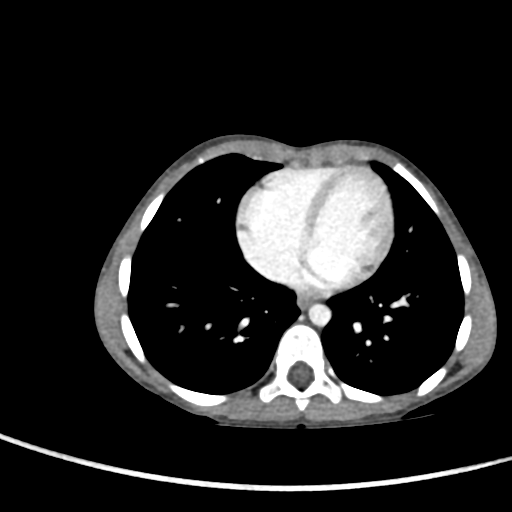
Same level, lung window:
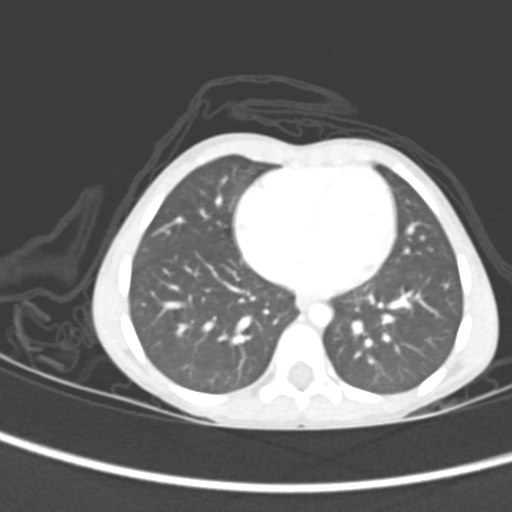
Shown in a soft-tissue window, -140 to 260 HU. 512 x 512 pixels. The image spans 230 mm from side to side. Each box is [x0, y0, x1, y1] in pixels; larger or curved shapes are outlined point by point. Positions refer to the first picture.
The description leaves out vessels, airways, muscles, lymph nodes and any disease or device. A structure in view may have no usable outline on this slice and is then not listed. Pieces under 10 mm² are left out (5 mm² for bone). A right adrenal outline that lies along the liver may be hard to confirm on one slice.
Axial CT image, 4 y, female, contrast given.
Anatomy:
Right lung: outline 229,154 275,165 275,168 261,174 237,200 233,212 233,235 242,260 268,282 292,292 298,313 281,332 266,369 252,383 226,393 207,393 174,382 146,356 130,318 128,293 134,255 164,199 195,168 with a hole 165,301 179,301 182,305 165,310 with a hole 245,315 250,315 252,321 242,334 250,338 242,344 233,344 230,340 235,326
Heart: outline 339,165 369,167 387,190 393,229 389,247 378,266 360,283 330,294 295,290 262,275 246,258 236,232 238,208 246,192 265,175 284,167
Spinal canal: [288, 361, 312, 388]
Esophagus: [297, 293, 314, 309]
Left lung: outline 376,164 386,166 402,178 439,221 455,255 463,295 461,320 447,358 418,385 397,393 375,393 347,383 336,372 322,342 324,329 334,317 330,301 367,282 380,269 396,239 394,197 386,180 374,168 with a hole 406,291 412,293 410,308 391,310 387,307 with a hole 384,313 394,317 391,324 381,322 with a hole 356,319 364,325 364,332 357,336 351,331 351,323
Bones: [118, 257, 130, 295]; [121, 315, 143, 361]; [140, 194, 162, 229]; outline 172,385 193,392 223,396 225,399 215,405 201,406 192,403 177,394 170,387; outline 296,325 307,326 316,333 324,362 323,371 340,391 338,402 334,403 326,395 318,392 306,398 308,402 301,410 296,403 296,398 285,394 278,394 267,402 260,398 260,391 276,378 277,364 275,360 282,338 287,331 with a hole 299,359 313,368 315,377 303,392 299,392 286,380 289,367; [341, 384, 380, 402]; outline 397,164 401,165 425,188 437,208 436,212 419,192 394,169 394,167; [418, 368, 445, 395]; [456, 316, 471, 350]; [458, 256, 471, 293]
Skin surface: outline 228,136 258,136 295,145 362,140 387,148 414,166 449,208 473,250 491,292 496,337 491,355 480,371 456,389 398,419 325,428 225,425 172,403 127,374 107,351 96,327 94,295 104,261 131,214 160,177 194,148